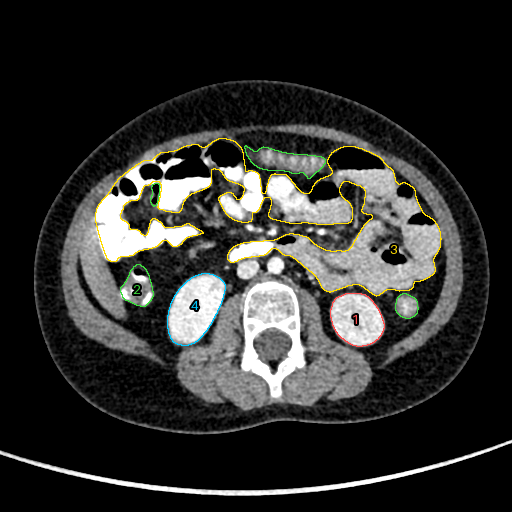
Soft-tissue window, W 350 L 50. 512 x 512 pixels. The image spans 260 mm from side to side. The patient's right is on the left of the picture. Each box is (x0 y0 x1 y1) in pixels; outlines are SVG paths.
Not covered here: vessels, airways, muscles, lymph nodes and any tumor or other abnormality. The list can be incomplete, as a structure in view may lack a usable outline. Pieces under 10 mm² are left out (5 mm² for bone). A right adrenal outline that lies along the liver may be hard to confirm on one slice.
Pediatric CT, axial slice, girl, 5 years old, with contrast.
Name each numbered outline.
1: left kidney
2: large intestine
3: small intestine
4: right kidney
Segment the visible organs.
Liver: outline M91 217L94 221L99 245L123 303L125 311L123 319H116L100 304L92 293L82 269L80 243L85 227Z
Small intestine: outline M218 138L233 140L241 147L245 170L259 174L263 193L270 175L274 173L286 174L302 192L308 193L317 180L332 172L327 159L331 152L343 146H355L379 156L393 170L399 184L405 182L414 188L422 211L439 228L441 239L433 259L434 273L415 281L409 290L387 289L376 296L358 284L326 291L310 271L275 248L264 255L230 262L227 254L237 244L273 240L289 233L306 236L326 250L344 251L372 216L361 211L364 189L344 181L339 191L352 207V219L348 223H289L272 219L268 216L269 197H265L259 209L252 213L251 221H237L225 213L218 197L231 192L239 199L244 188L227 180L214 168L210 185L189 195L179 212L157 207L161 185L153 181L143 187L137 200L127 202L120 214L131 229H137L144 235L152 218L165 227L189 223L203 233L187 237L177 246L163 240L155 247L121 256L116 261L108 260L98 234L95 212L117 179L136 164L151 160L160 152L191 144L204 147Z
Large intestine: (120 264 153 306); (150 183 160 206); outline M245 145L254 151L263 146L287 153L321 156L325 159V163L310 178H307L302 172L291 173L283 170L262 169L250 161L245 152Z; (395 293 418 318)
Right kidney: outline M201 273L213 274L224 282L225 290L221 304L211 324L197 341L188 345L177 344L170 338L167 328L170 303L178 289L187 280Z
Left kidney: (330 293 384 346)
Skeleton: outline M264 282L283 284L293 291L299 315V342L303 349V365L297 366L282 379L281 392L276 397L271 394L270 386L264 378L242 367L246 345L244 330L246 295L254 286Z with a hole M268 327L284 331L292 340L288 356L279 364L274 374L258 359L252 344L253 339Z
Outer skin contour: outline M241 79L304 84L349 98L381 113L426 145L467 194L481 224L487 247V307L479 338L468 360L453 380L429 399L395 415L367 422L279 421L209 436L171 435L129 425L98 409L74 390L54 363L38 321L33 269L40 229L59 190L102 141L140 113L188 90Z